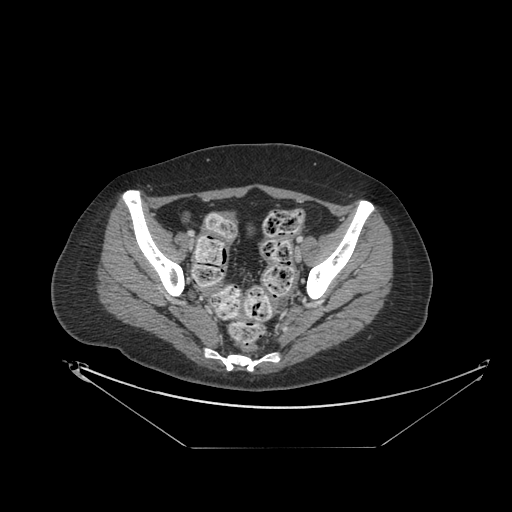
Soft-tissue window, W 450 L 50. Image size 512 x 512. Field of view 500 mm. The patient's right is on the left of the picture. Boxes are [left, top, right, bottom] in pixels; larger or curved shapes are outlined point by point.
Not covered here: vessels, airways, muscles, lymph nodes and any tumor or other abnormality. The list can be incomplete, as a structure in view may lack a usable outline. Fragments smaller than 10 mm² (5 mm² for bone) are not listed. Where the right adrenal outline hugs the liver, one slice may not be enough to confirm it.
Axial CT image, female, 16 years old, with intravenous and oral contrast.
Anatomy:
[{"structure": "small intestine", "location": ["outline 184,211 190,213 190,220 187,223 182,223 180,220 182,212"]},
{"structure": "large intestine", "location": ["outline 300,207 305,212 305,221 302,230 292,239 297,280 288,306 266,320 223,320 218,317 196,287 190,269 192,250 206,215 211,211 237,212 238,230 229,247 223,283 249,288 260,283 266,266 258,250 258,243 264,235 264,218 274,208 291,210"]},
{"structure": "rectum", "location": ["outline 234,320 253,320 261,322 265,326 264,333 255,341 255,345 257,348 255,350 245,352 234,344 228,333 227,328 228,324"]},
{"structure": "urinary bladder", "location": ["outline 249,223 255,227 255,233 251,236 249,236 246,232 246,226"]},
{"structure": "skeleton", "location": ["outline 129,190 137,191 139,193 144,219 156,247 168,259 175,262 182,269 184,286 178,295 173,296 168,293 163,286 158,273 137,244 131,214 123,198 123,195", "outline 206,348 216,352 223,358 226,358 231,355 239,355 245,356 252,361 257,361 268,354 275,353 279,360 276,362 268,360 261,361 257,363 251,371 247,369 246,364 241,365 239,363 233,363 233,367 230,370 228,370 225,364 220,359 215,357 207,357 205,355", "outline 362,200 369,202 373,206 373,209 363,223 352,254 346,264 330,282 323,294 318,298 313,299 309,296 306,289 310,270 329,257 339,245"]},
{"structure": "outer skin contour", "location": ["outline 265,143 293,144 327,154 381,182 398,198 421,236 433,276 427,317 412,339 374,363 336,379 293,389 238,391 178,379 141,365 116,349 83,343 66,332 52,308 52,273 75,223 106,185 132,170 195,150 227,144"]}]